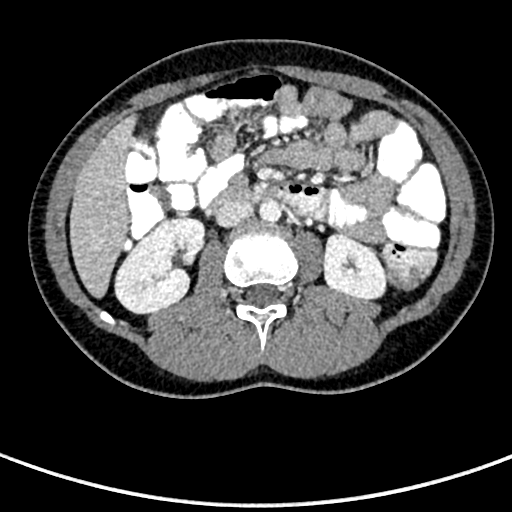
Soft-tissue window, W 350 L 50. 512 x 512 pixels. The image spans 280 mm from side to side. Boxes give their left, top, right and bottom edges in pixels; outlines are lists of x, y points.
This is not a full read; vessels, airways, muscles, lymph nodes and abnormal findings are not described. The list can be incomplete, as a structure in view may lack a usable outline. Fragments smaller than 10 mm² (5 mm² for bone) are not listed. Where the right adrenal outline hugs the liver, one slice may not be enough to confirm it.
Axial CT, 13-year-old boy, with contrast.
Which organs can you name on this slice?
Liver, right kidney, large intestine, small intestine, duodenum, spinal canal and left kidney.
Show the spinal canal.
Outline (258, 283) (268, 284) (272, 286) (275, 290) (275, 299) (272, 303) (265, 307) (257, 307) (251, 304) (246, 298) (246, 292) (248, 288) (251, 285).
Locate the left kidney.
Outline (334, 234) (354, 240) (376, 256) (386, 279) (385, 291) (382, 295) (375, 299) (355, 297) (340, 292) (327, 283) (324, 276) (325, 250) (328, 237).
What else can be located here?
Liver: outline (132, 115) (136, 117) (123, 168) (127, 232) (107, 288) (98, 298) (87, 289) (74, 262) (69, 231) (70, 209) (78, 177) (87, 159) (119, 122)
Right kidney: outline (177, 217) (194, 218) (204, 224) (202, 246) (193, 263) (182, 266) (189, 278) (185, 294) (177, 302) (150, 313) (128, 310) (117, 300) (114, 292) (118, 268) (140, 240) (163, 221)
Large intestine: outline (155, 179) (160, 182) (181, 181) (191, 184) (196, 194) (195, 206) (189, 215) (174, 215) (160, 220) (125, 252) (123, 248) (129, 232) (125, 184) (150, 182); outline (197, 92) (200, 92) (208, 100) (225, 102) (227, 104) (226, 110) (208, 122) (203, 122) (199, 120) (187, 109) (182, 101) (182, 99) (185, 96); outline (393, 241) (417, 249) (432, 249) (438, 254) (437, 261) (431, 273) (412, 291) (399, 290) (389, 283) (381, 252) (388, 242)
Small intestine: outline (258, 71) (274, 72) (281, 76) (284, 84) (295, 86) (298, 103) (312, 85) (352, 98) (352, 110) (341, 119) (347, 132) (357, 116) (373, 110) (386, 110) (409, 123) (422, 142) (422, 160) (437, 167) (444, 186) (445, 216) (438, 225) (438, 245) (414, 246) (390, 239) (379, 246) (372, 246) (305, 217) (274, 197) (242, 184) (224, 187) (200, 211) (197, 189) (190, 180) (161, 180) (159, 176) (144, 181) (125, 178) (131, 137) (155, 126) (171, 102) (178, 100) (196, 121) (209, 124) (225, 113) (230, 104) (224, 99) (208, 98) (202, 91) (225, 80)
Duodenum: outline (228, 188) (244, 188) (258, 192) (263, 195) (263, 198) (257, 203) (228, 201) (218, 206) (213, 212) (210, 213) (208, 211) (210, 203) (222, 191)
Skeleton: left=101, top=313, right=112, bottom=322; outline (265, 234) (276, 236) (286, 243) (297, 264) (294, 275) (284, 283) (263, 281) (247, 285) (233, 283) (228, 278) (224, 268) (231, 245) (236, 240) (248, 235); outline (273, 304) (282, 304) (285, 307) (285, 314) (282, 317) (278, 317) (270, 322) (265, 334) (265, 341) (262, 344) (257, 327) (251, 321) (239, 317) (236, 311) (240, 305) (253, 306) (259, 309) (263, 309)
Outer skin contour: outline (238, 38) (314, 42) (350, 52) (382, 66) (430, 98) (461, 131) (481, 165) (493, 205) (493, 248) (481, 288) (463, 318) (443, 342) (414, 367) (396, 377) (346, 393) (303, 393) (261, 386) (204, 399) (155, 395) (115, 379) (89, 359) (64, 332) (40, 294) (28, 252) (28, 216) (42, 171) (62, 139) (105, 94) (145, 66) (185, 48)